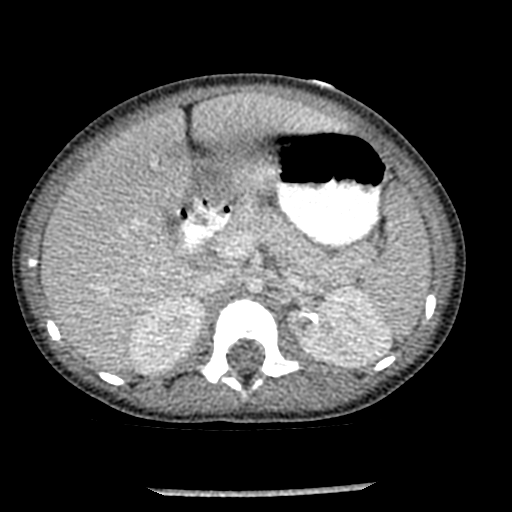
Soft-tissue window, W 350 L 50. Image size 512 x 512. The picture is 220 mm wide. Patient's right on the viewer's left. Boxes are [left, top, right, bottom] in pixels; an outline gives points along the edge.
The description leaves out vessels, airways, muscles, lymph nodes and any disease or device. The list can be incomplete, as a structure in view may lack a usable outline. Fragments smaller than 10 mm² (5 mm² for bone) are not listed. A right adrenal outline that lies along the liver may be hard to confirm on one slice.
Pediatric CT, axial slice, girl aged 3, with intravenous and oral contrast.
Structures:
[{"structure": "spinal canal", "location": ["outline 244,339 253,340 263,347 264,358 261,365 256,370 248,372 237,371 231,368 226,359 226,351 229,346 233,342"]},
{"structure": "liver", "location": ["outline 176,107 181,108 184,115 192,181 163,207 163,216 172,256 197,271 197,282 191,291 160,297 142,311 129,328 125,341 125,356 132,371 112,372 98,367 80,354 65,338 54,318 41,280 46,226 62,191 90,158 136,124", "outline 246,91 305,103 350,126 274,129 224,145 209,145 194,139 194,105 218,96"]},
{"structure": "gallbladder", "location": ["[166, 211, 183, 246]"]},
{"structure": "spleen", "location": ["outline 391,182 402,183 415,201 425,224 430,251 429,286 423,309 409,335 399,344 391,322 360,282 362,274 386,246 387,220 383,195"]},
{"structure": "stomach", "location": ["outline 277,131 357,134 379,152 389,174 379,194 379,221 364,237 343,248 325,247 309,239 296,226 280,206 275,192 260,199 239,199 198,183 197,166 206,152"]},
{"structure": "pancreas", "location": ["outline 250,202 272,206 303,238 321,250 347,250 377,230 381,234 381,250 351,281 331,286 317,286 303,279 283,264 266,242 252,231 243,230 236,234 227,253 221,255 214,244 215,235 229,223 242,205"]},
{"structure": "duodenum", "location": ["outline 200,193 217,193 233,204 233,211 229,220 211,236 211,244 220,262 219,268 213,271 201,270 196,265 178,259 174,254 175,250 181,247 186,240 186,233 177,207 191,196"]},
{"structure": "right kidney", "location": ["outline 171,297 191,297 198,300 205,310 202,328 194,346 183,360 156,376 144,375 130,361 128,349 130,335 136,322 151,306"]},
{"structure": "left kidney", "location": ["outline 346,285 357,286 364,292 393,334 393,343 383,356 359,367 339,367 312,356 296,341 286,323 286,314 290,310 317,306 328,291"]},
{"structure": "bones", "location": ["[30, 260, 35, 265]", "[47, 320, 60, 340]", "[100, 372, 123, 385]", "outline 243,299 258,303 271,314 276,325 278,351 285,360 296,362 298,367 277,376 265,374 261,369 265,359 264,347 253,338 241,337 227,349 225,358 228,369 216,382 211,382 202,370 212,357 218,318 221,311 229,304", "[222, 377, 241, 390]", "[254, 380, 261, 387]", "[375, 356, 394, 370]", "[426, 295, 435, 318]"]},
{"structure": "skin surface", "location": ["outline 240,72 280,74 329,84 375,111 415,148 445,189 461,226 465,276 459,308 449,333 434,355 397,389 355,413 319,421 271,424 169,423 134,417 109,407 74,386 37,347 20,311 13,282 12,252 17,223 32,189 52,160 79,131 102,113 163,84 203,75"]}]